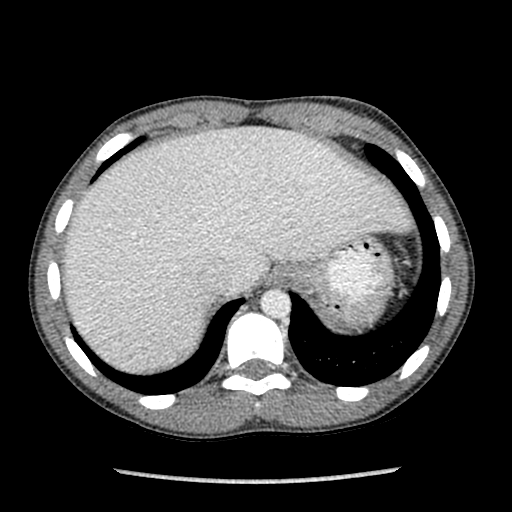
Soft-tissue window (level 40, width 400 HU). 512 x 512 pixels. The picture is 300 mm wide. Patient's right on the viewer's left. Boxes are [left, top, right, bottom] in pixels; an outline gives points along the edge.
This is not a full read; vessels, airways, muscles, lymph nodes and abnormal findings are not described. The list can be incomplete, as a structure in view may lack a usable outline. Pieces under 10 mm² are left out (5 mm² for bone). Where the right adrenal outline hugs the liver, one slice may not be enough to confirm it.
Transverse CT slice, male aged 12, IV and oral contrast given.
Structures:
Spinal canal: [243, 360, 269, 379]
Right lung: outline 235,300 240,303 225,325 221,345 213,362 200,379 181,389 169,393 137,391 109,377 89,355 93,355 112,370 127,376 150,377 165,374 185,364 199,350 214,317 225,305
Left lung: outline 369,144 388,154 419,194 437,238 439,287 429,327 400,365 368,383 337,385 313,375 298,358 289,333 292,297 300,298 331,334 359,338 378,332 403,311 424,270 424,244 416,217 400,189 369,158 366,153
Liver: outline 240,126 281,128 319,141 386,185 401,202 410,226 400,234 364,232 305,261 272,263 256,288 220,297 211,305 197,339 183,361 155,373 124,371 88,344 70,316 62,272 72,217 96,182 128,156 168,140
Stomach: outline 364,236 374,238 387,251 392,266 392,288 380,315 356,333 330,329 295,283 271,277 270,272 277,264 314,262
Bones: [48, 264, 59, 297]; [56, 200, 71, 231]; outline 68,339 72,340 87,357 93,373 89,373 86,371 72,356 66,344 66,341; outline 119,134 126,134 128,136 127,141 108,157 104,159 99,159 97,155 103,145; [141, 394, 173, 409]; [224, 374, 288, 393]; [228, 314, 283, 367]; [338, 387, 366, 401]; outline 398,152 406,154 415,163 423,176 422,184 419,184 414,181 406,172 398,159; outline 424,347 427,348 427,354 422,362 409,375 403,377 402,369 406,361 415,352; [434, 217, 449, 250]; [438, 279, 451, 313]
Skin surface: outline 200,95 248,100 329,95 365,102 381,110 404,131 447,189 465,227 473,255 475,279 471,306 455,343 436,372 388,414 355,429 321,435 257,433 219,441 173,439 147,431 98,406 69,381 44,347 30,310 28,273 36,231 54,190 91,142 120,117 156,102